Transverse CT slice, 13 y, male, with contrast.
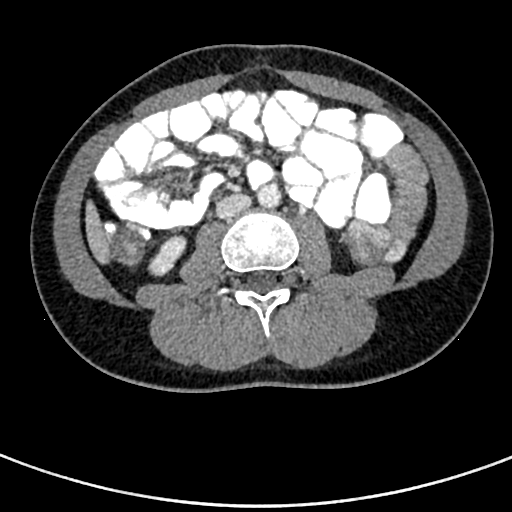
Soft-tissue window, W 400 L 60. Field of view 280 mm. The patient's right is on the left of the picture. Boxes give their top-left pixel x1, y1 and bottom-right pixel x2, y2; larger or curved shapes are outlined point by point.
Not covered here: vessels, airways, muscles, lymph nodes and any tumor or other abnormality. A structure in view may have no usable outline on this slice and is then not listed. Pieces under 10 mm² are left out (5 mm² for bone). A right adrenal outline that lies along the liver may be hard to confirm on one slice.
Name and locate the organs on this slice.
| Label | Position |
|---|---|
| Liver | outline [88, 198, 90, 198, 93, 202, 107, 242, 110, 260, 109, 263, 106, 265, 100, 263, 94, 257, 86, 237, 85, 207] |
| Small bowel | outline [234, 88, 296, 90, 309, 94, 326, 108, 376, 112, 393, 119, 424, 160, 429, 173, 427, 205, 413, 241, 409, 244, 393, 229, 358, 217, 352, 217, 339, 229, 331, 229, 310, 208, 287, 199, 282, 187, 273, 180, 257, 189, 250, 189, 237, 179, 225, 178, 202, 217, 193, 225, 157, 229, 115, 215, 93, 180, 94, 168, 109, 145, 128, 126, 149, 114, 212, 92] |
| Large bowel | x1=104 y1=220 x2=153 y2=268; x1=344 y1=219 x2=407 y2=265 |
| Right kidney | x1=149 y1=236 x2=186 y2=275 |
| Bone | outline [251, 213, 278, 216, 289, 225, 297, 240, 298, 250, 295, 259, 288, 266, 282, 269, 263, 268, 237, 271, 226, 264, 222, 254, 222, 241, 239, 219]; outline [283, 288, 286, 288, 289, 291, 289, 297, 287, 301, 278, 304, 270, 312, 268, 317, 269, 335, 267, 336, 265, 334, 264, 328, 257, 311, 249, 305, 242, 305, 238, 303, 235, 297, 235, 293, 237, 291, 252, 291, 261, 296, 264, 296, 273, 290] |
| Body surface (skin) | outline [214, 44, 304, 44, 345, 54, 406, 86, 428, 104, 459, 139, 487, 193, 493, 221, 493, 252, 487, 281, 475, 310, 457, 336, 434, 357, 400, 375, 355, 387, 253, 386, 210, 393, 179, 393, 129, 383, 97, 369, 56, 330, 38, 294, 30, 260, 32, 215, 50, 167, 82, 123, 123, 86, 173, 56] |